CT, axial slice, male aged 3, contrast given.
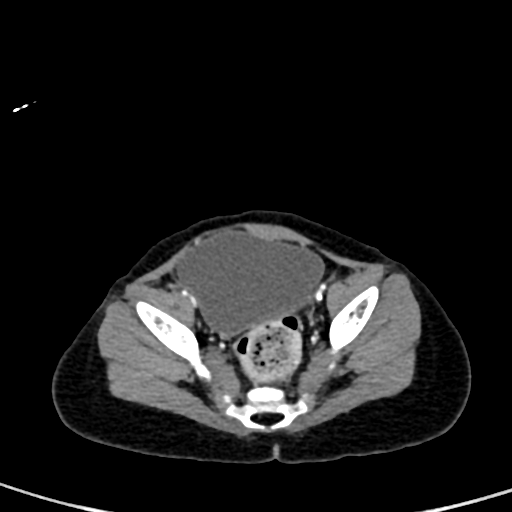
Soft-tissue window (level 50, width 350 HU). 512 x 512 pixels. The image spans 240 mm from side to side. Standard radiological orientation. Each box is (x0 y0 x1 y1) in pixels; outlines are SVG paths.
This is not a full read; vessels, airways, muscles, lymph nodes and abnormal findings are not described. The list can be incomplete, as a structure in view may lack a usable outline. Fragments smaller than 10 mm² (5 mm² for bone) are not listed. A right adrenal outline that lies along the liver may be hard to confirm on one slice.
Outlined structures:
Bladder: outline M232 231L297 246L319 256L323 261V272L309 301L293 311L234 333H222L210 327L203 317L196 294L178 280L176 265L185 252L202 240Z
Rectum: outline M288 314L299 316L303 323L299 365L286 387L252 382L243 373L236 359L232 350L233 342L250 329Z
Bone: outline M139 302H145L167 314L184 325L194 335L197 342L199 360L208 371V377L200 375L187 358L170 349L149 329L137 312L136 306Z; outline M265 387L279 390L282 393L283 402L285 404L294 405L300 401L303 402L306 406L305 411L297 414L287 425L280 427L273 426L284 419L285 415L282 412H254L249 416V419L253 423L263 427L258 428L248 427L237 417L226 412L231 405L238 408L246 405L250 399L248 394L252 390Z; outline M372 286L377 289L378 293L375 305L367 321L352 340L335 350L332 346L329 335L332 321L354 298Z
Body surface (skin): outline M246 210L289 212L329 226L379 250L423 282L455 326L469 359L471 377L467 401L456 421L445 432L419 445L378 455L309 464L230 465L161 458L116 449L90 441L64 423L52 398L54 370L65 349L113 284L162 238L199 220Z